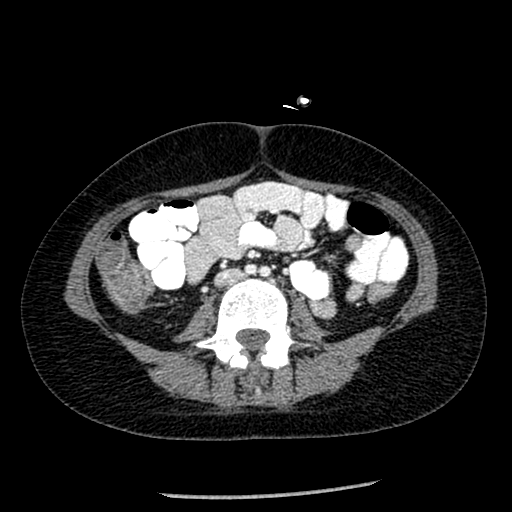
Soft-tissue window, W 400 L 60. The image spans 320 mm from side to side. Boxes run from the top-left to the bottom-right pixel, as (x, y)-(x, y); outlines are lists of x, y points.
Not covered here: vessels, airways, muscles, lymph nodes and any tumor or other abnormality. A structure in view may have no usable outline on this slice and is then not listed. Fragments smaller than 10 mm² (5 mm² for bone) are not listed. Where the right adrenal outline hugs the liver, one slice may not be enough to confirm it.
Transverse CT slice, female aged 12, with intravenous and oral contrast.
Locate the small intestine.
Outline (263, 181) (279, 181) (345, 199) (361, 200) (383, 210) (389, 217) (392, 230) (403, 238) (407, 246) (409, 261) (404, 276) (397, 284) (371, 280) (362, 295) (348, 303) (344, 298) (350, 282) (346, 268) (346, 239) (352, 230) (345, 228) (331, 232) (326, 221) (321, 219) (313, 230) (313, 247) (309, 249) (279, 251) (251, 247) (237, 260) (218, 259) (197, 284) (185, 283) (169, 290) (156, 286) (149, 270) (139, 259) (136, 242) (128, 231) (128, 223) (135, 214) (167, 199) (231, 195) (243, 186); (289, 259)-(338, 319); 80.1 cm².
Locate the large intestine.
Outline (114, 229) (118, 229) (124, 235) (130, 257) (145, 268) (154, 286) (153, 294) (146, 300) (143, 308) (134, 314) (122, 310) (112, 301) (106, 291) (95, 260) (95, 253) (100, 242); (367, 282)-(397, 305); 13.9 cm².
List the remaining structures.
- Bones: outline (248, 279) (270, 283) (281, 293) (286, 303) (286, 333) (292, 343) (287, 349) (287, 363) (277, 368) (265, 366) (261, 362) (260, 358) (266, 352) (265, 344) (270, 337) (264, 329) (243, 328) (236, 333) (235, 339) (242, 346) (239, 352) (247, 359) (244, 368) (232, 367) (228, 360) (222, 361) (213, 349) (197, 345) (215, 334) (218, 313) (226, 292) (235, 284)
- Skin surface: outline (219, 121) (256, 125) (313, 124) (358, 138) (410, 172) (454, 216) (469, 239) (481, 268) (487, 316) (475, 367) (460, 390) (441, 408) (412, 423) (365, 435) (189, 441) (143, 437) (101, 425) (70, 409) (44, 384) (28, 353) (20, 314) (24, 282) (44, 236) (66, 207) (94, 179) (130, 151) (172, 130)